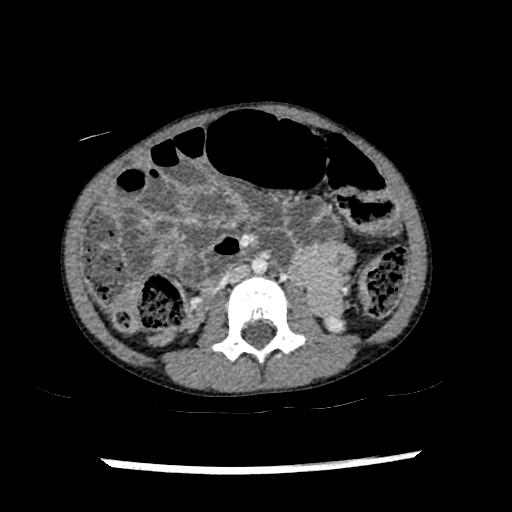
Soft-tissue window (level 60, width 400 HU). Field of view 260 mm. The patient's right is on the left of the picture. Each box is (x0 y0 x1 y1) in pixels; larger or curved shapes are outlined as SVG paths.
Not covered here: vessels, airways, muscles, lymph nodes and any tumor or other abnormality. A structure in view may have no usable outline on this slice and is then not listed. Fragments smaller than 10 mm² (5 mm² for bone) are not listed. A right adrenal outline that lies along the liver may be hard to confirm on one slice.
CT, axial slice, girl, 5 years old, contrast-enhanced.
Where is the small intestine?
Outline M195 126L203 128V157L217 175L243 182L283 203L314 195L334 213L341 223L343 240L356 252L353 273L339 290L344 300L340 314L313 315L303 287L287 272L271 268L269 248L260 250L250 263L211 275L197 289L187 287L160 271L132 275L125 254L122 210L136 202L148 186L146 152L155 144Z with a hole M246 232L255 234L257 241L251 247L241 249L239 240Z; 58.4 cm².
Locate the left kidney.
At (324 316 347 333).
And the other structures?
- Large intestine: outline M127 168L142 170L147 180L137 198L119 210L121 245L128 273L135 279L148 273L168 277L184 291L189 305L187 327L172 341L160 346L151 345L146 333L118 331L88 289L80 266V238L86 217L117 174Z; outline M244 108L260 109L295 120L321 138L332 131L348 138L369 157L389 184L401 215L400 232L390 237H377L352 229L340 214L325 180L312 189L273 190L218 172L205 154L206 128L219 115Z; outline M396 244L405 246L409 253L407 282L393 311L385 317L372 319L362 309L358 293V279L364 265L371 256Z; 65.6 cm²
- Right kidney: (181 336 189 343)
- Duodenum: (202 274 224 294)
- Bones: outline M250 278L266 279L280 288L286 301L288 327L294 334L302 335L305 339L302 344L287 353L279 348L269 351L262 361L255 354L245 351L231 360L222 351L214 350L212 346L222 342L228 336L227 306L230 296L237 285Z with a hole M251 317L270 319L278 329L274 338L261 351L249 345L240 336L243 324Z
- Skin surface: outline M262 102L297 106L332 120L365 139L403 176L419 204L429 236L431 281L425 306L413 328L392 350L365 367L324 385L241 397H205L163 387L111 361L87 339L76 323L66 300L60 268L61 240L68 214L87 182L130 146L192 114L218 107Z